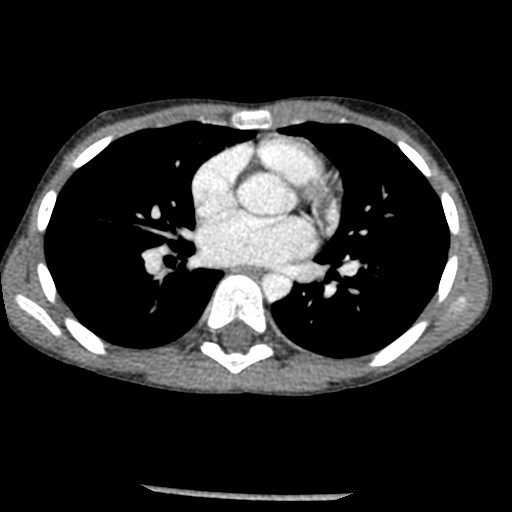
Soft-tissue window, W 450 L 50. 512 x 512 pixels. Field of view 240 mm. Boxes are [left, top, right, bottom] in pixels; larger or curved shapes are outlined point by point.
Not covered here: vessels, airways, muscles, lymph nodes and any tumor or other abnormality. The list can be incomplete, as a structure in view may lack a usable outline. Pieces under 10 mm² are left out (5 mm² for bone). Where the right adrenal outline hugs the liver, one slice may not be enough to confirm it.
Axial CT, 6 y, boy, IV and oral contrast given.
Anatomy:
Right lung: outline 184,122 254,133 250,139 226,145 196,169 190,186 195,221 192,229 180,226 174,233 152,230 169,240 183,239 193,245 193,252 184,265 189,271 205,268 219,270 222,275 197,320 179,337 154,347 118,345 84,325 58,292 44,251 46,229 58,195 70,177 112,142 140,130 166,128 with a hole 154,204 161,212 157,220 149,215 with a hole 164,242 176,255 165,258 165,263 174,270 159,283 145,271 140,254 144,249; 60.9 cm²
Heart: outline 266,133 302,138 330,162 341,186 337,225 315,253 291,265 277,268 254,263 221,267 203,265 195,258 193,244 195,173 222,148; 36.8 cm²
Spinal canal: [221, 320, 251, 351]
Esophagus: [232, 265, 265, 281]
Left lung: outline 304,122 353,124 392,142 427,180 439,199 447,223 447,259 435,292 407,329 388,344 364,355 336,358 310,351 289,339 272,315 272,304 284,298 295,283 321,283 325,298 336,292 339,283 335,279 326,279 330,266 319,263 315,257 340,223 344,193 340,172 307,138 280,131 with a hole 346,255 361,264 351,277 341,277 336,271; 54.4 cm²
Bones: outline 18,295 27,298 39,306 48,315 58,328 60,333 58,335 54,334 37,318 23,309 16,299; [37, 191, 55, 230]; [37, 264, 55, 301]; outline 67,319 77,322 91,332 101,342 104,352 95,353 90,351 81,344 68,329 66,325; outline 108,136 110,136 111,139 99,152 81,165 77,167 73,165 73,162 86,148; outline 205,342 216,344 221,351 227,355 232,353 246,355 253,346 258,344 264,344 271,349 272,353 267,357 251,363 237,373 233,373 225,366 202,351 201,347; [208, 275, 265, 332]; [233, 110, 271, 128]; outline 421,322 426,323 425,327 417,339 407,349 397,357 383,365 371,365 375,357 382,350 415,325; outline 401,141 415,150 421,156 430,171 429,175 423,173 403,152 398,144; outline 453,256 457,258 457,268 455,276 447,295 440,301 438,292 440,280 446,265; [441, 192, 458, 233]
Skin surface: outline 300,96 346,97 387,106 415,122 440,150 463,191 491,276 489,305 469,332 385,379 350,389 305,396 188,393 149,387 54,359 29,345 16,333 1,303 1,250 12,237 50,163 81,127 106,111 155,100 263,102